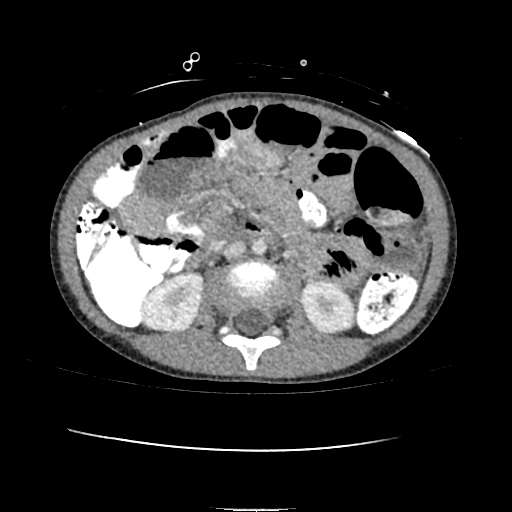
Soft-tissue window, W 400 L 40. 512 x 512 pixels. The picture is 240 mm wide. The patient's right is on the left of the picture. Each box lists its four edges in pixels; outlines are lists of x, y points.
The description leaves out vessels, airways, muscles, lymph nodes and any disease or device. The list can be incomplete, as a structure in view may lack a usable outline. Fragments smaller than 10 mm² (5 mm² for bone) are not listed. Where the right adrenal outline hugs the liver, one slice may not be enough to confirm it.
Transverse CT slice, female aged 3, with intravenous contrast.
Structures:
Large intestine: outline (89, 197) (99, 200) (113, 213) (132, 235) (135, 253) (140, 260) (162, 276) (143, 296) (140, 320) (134, 326) (114, 321) (100, 308) (81, 267) (75, 244) (76, 227) (80, 208); left=293, top=186, right=327, bottom=227; left=334, top=225, right=341, bottom=234; outline (372, 144) (382, 144) (390, 149) (418, 181) (424, 203) (421, 218) (415, 225) (406, 228) (386, 227) (374, 222) (358, 207) (353, 193) (354, 165) (360, 152); outline (379, 271) (407, 274) (416, 281) (417, 289) (408, 308) (392, 324) (377, 333) (367, 333) (359, 327) (357, 322) (358, 304) (367, 282) (373, 274). Small intestine: outline (268, 101) (297, 106) (327, 122) (353, 127) (366, 134) (368, 142) (356, 155) (351, 170) (355, 206) (376, 226) (390, 231) (407, 231) (415, 238) (421, 248) (421, 258) (414, 268) (408, 271) (377, 269) (359, 286) (345, 290) (334, 283) (307, 277) (288, 249) (261, 238) (223, 239) (197, 266) (174, 273) (163, 273) (138, 255) (132, 231) (93, 193) (91, 187) (96, 179) (124, 149) (146, 136) (207, 112) with a hole (295, 184) (309, 187) (323, 199) (331, 219) (326, 227) (313, 229) (301, 220) (291, 197) with a hole (335, 223) (343, 226) (341, 236) (332, 229). The right kidney is at outline (184, 273) (198, 273) (202, 277) (199, 307) (191, 324) (185, 329) (175, 332) (147, 327) (141, 316) (141, 307) (147, 294) (164, 280). Left kidney: left=301, top=281, right=354, bottom=332. The skeleton is at outline (229, 334) (236, 334) (251, 340) (263, 336) (272, 336) (276, 338) (278, 342) (276, 345) (265, 349) (258, 356) (255, 366) (252, 369) (250, 369) (247, 367) (246, 361) (242, 353) (237, 348) (227, 345) (224, 342) (224, 338); left=232, top=262, right=275, bottom=292. The outer skin contour is at outline (234, 93) (316, 98) (391, 126) (409, 136) (425, 151) (444, 183) (456, 225) (455, 263) (445, 297) (431, 321) (413, 341) (361, 373) (305, 385) (218, 383) (172, 377) (144, 367) (102, 343) (77, 320) (60, 293) (50, 255) (51, 222) (60, 191) (80, 160) (104, 140) (129, 128) (207, 98).